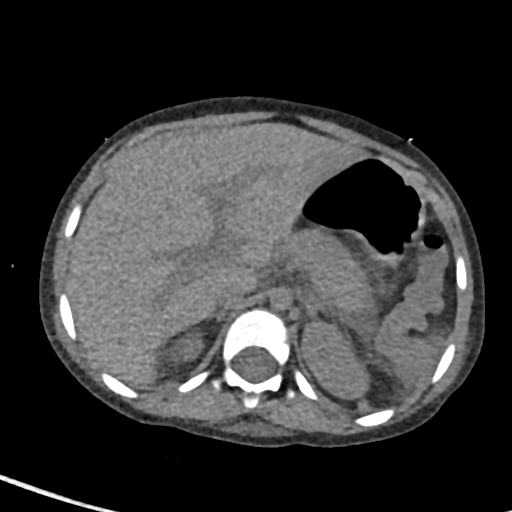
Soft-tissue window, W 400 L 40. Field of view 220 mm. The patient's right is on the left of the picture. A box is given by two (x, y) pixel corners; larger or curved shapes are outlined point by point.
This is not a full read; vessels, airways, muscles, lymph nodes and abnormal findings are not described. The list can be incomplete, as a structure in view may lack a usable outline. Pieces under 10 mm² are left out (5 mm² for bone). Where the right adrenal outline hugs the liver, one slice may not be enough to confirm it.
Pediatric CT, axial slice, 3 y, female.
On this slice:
| Organ or tissue | Where |
|---|---|
| Liver | outline (264, 124) (290, 126) (365, 152) (337, 166) (310, 189) (251, 289) (222, 301) (200, 320) (162, 341) (155, 355) (156, 376) (150, 385) (135, 386) (96, 367) (84, 347) (74, 319) (69, 269) (80, 226) (97, 194) (129, 161) (162, 142) (196, 132) |
| Right kidney | outline (196, 327) (201, 329) (205, 337) (201, 352) (194, 359) (182, 365) (174, 367) (166, 365) (164, 362) (164, 358) (170, 345) (179, 337) |
| Right adrenal gland | (205, 308)-(226, 322) |
| Spinal canal | outline (249, 347) (261, 347) (270, 354) (275, 363) (275, 370) (272, 375) (260, 381) (251, 381) (242, 377) (235, 371) (233, 366) (234, 357) (239, 352) |
| Pancreas | outline (301, 230) (324, 232) (336, 238) (345, 247) (369, 290) (371, 300) (367, 305) (357, 310) (343, 310) (328, 304) (316, 293) (304, 269) (281, 249) (282, 243) (290, 234) |
| Left kidney | outline (313, 321) (324, 321) (335, 325) (367, 370) (370, 385) (361, 397) (346, 400) (332, 395) (319, 384) (309, 370) (302, 356) (301, 339) (304, 326) |
| Stomach | outline (369, 156) (377, 157) (396, 169) (420, 191) (425, 202) (420, 237) (411, 255) (399, 266) (378, 261) (354, 235) (312, 224) (302, 215) (302, 207) (316, 186) (339, 168) |
| Left adrenal gland | (307, 304)-(315, 318) |
| Small intestine | outline (346, 234) (356, 239) (377, 263) (387, 268) (402, 270) (405, 275) (401, 290) (376, 326) (369, 340) (358, 336) (346, 321) (346, 317) (349, 314) (364, 309) (373, 301) (373, 295) (366, 277) (346, 246) (344, 237) |
| Large intestine | outline (429, 232) (436, 233) (444, 240) (448, 253) (448, 266) (443, 281) (443, 310) (429, 317) (423, 345) (391, 362) (378, 352) (374, 338) (380, 324) (404, 293) (412, 258) (422, 238) |
| Spleen | outline (430, 344) (435, 345) (436, 353) (431, 358) (416, 383) (410, 389) (406, 388) (398, 377) (395, 371) (395, 367) (404, 359) |
| Skeleton | (60, 296)-(75, 337); (66, 208)-(79, 236); (103, 374)-(135, 396); (180, 373)-(206, 391); outline (253, 311) (267, 312) (280, 320) (285, 330) (283, 342) (288, 347) (287, 357) (282, 363) (266, 347) (256, 344) (246, 345) (229, 359) (227, 360) (225, 358) (224, 347) (232, 325) (242, 315); outline (229, 368) (243, 380) (251, 384) (258, 384) (274, 376) (279, 375) (279, 386) (276, 390) (265, 389) (259, 392) (255, 392) (252, 390) (246, 391) (238, 385) (230, 385) (228, 383) (226, 379) (226, 371); (296, 373)-(315, 398); (357, 410)-(392, 425); (433, 345)-(454, 381); (457, 258)-(466, 288) |
| Outer skin contour | outline (224, 96) (294, 100) (340, 110) (367, 120) (411, 142) (437, 166) (456, 191) (471, 221) (481, 257) (485, 292) (483, 340) (478, 356) (460, 386) (417, 427) (378, 441) (335, 447) (258, 447) (211, 439) (143, 423) (116, 411) (88, 391) (54, 351) (40, 314) (39, 274) (48, 230) (68, 185) (92, 153) (131, 121) (169, 106) |